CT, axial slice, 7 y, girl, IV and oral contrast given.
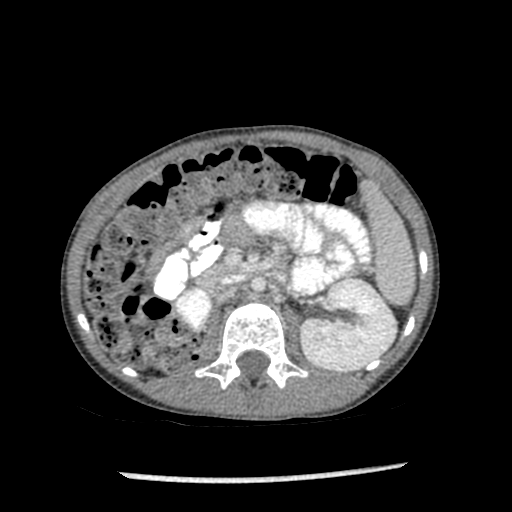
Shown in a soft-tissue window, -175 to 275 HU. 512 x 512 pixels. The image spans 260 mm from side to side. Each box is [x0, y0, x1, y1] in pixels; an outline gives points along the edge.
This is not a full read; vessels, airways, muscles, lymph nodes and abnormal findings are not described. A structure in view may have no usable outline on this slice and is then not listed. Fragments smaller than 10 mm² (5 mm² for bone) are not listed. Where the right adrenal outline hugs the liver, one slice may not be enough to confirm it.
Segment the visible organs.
Large intestine at outline 255,140 315,148 350,160 362,174 354,200 349,205 333,205 246,191 214,199 197,208 154,248 145,267 144,280 149,290 167,300 189,329 202,339 204,354 201,362 172,374 154,369 138,371 117,364 98,343 84,306 81,276 92,241 127,197 165,163 197,152. Small intestine: outline 243,193 260,193 276,200 308,202 351,212 367,227 371,273 338,279 312,295 293,295 286,290 289,280 287,245 274,242 262,248 226,248 172,300 154,293 145,274 153,252 162,241 206,204. Duodenum at [174, 287, 211, 332]; outline 243,273 249,273 251,274 251,277 247,281 232,285 215,294 212,294 212,290 218,285 223,277; [265, 270, 287, 283]. Pancreas at outline 218,264 228,266 230,272 223,275 211,289 202,287 196,283 198,277. The spinal canal is at [237, 351, 270, 374]. Left kidney: outline 351,278 362,279 384,300 397,324 396,337 379,357 353,371 338,372 316,367 302,351 300,328 311,317 331,322 352,321 355,316 350,311 334,307 327,297 329,288 335,282. The spleen is at outline 367,180 371,181 384,195 401,220 411,243 415,284 411,297 403,307 387,301 378,288 376,245 368,203 363,191 363,185. Skeleton at [78, 314, 88, 331]; [123, 367, 136, 376]; outline 250,303 266,305 275,312 282,325 285,354 289,360 299,364 307,372 305,377 290,375 281,388 267,373 271,361 269,356 255,348 246,349 237,356 235,362 240,373 225,388 222,388 216,377 208,375 198,377 195,374 197,370 209,366 220,356 224,328 230,314; [366, 360, 379, 369]; [404, 316, 414, 335]; [420, 251, 427, 273]. Outer skin contour at outline 270,125 310,127 365,146 388,160 408,181 427,212 438,251 439,291 427,332 406,365 383,388 360,405 337,415 283,421 243,421 179,415 139,403 116,390 90,367 66,327 60,277 72,229 84,207 101,187 148,154 207,130.